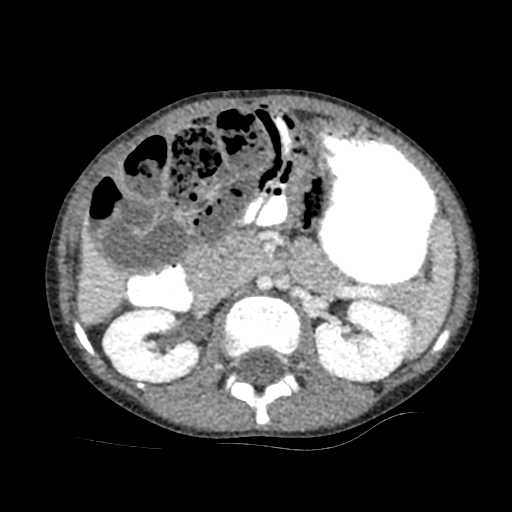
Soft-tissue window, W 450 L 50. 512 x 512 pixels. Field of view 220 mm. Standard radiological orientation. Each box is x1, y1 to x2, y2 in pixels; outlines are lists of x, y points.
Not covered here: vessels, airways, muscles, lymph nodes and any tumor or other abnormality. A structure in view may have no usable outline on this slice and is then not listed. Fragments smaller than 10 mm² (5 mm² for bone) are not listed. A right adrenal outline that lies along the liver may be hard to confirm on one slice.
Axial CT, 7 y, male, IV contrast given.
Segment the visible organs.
Vertebral canal at x1=245 y1=353 x2=279 y2=384. Liver: outline [86, 220, 88, 234, 94, 246, 103, 258, 122, 274, 124, 280, 124, 301, 103, 320, 91, 326, 82, 323, 77, 310, 82, 265, 83, 224]. The spleen is at outline [442, 218, 446, 218, 450, 223, 455, 248, 455, 272, 450, 305, 447, 315, 431, 343, 417, 357, 408, 360, 414, 339, 414, 318, 430, 283, 434, 232, 438, 221]. Stomach: outline [323, 127, 337, 128, 395, 146, 414, 163, 431, 186, 437, 201, 435, 216, 427, 239, 425, 259, 411, 278, 387, 286, 365, 284, 336, 268, 321, 250, 317, 230, 329, 200, 328, 171, 316, 146, 318, 131]. Pancreas at outline [242, 232, 253, 234, 261, 241, 261, 256, 239, 264, 219, 281, 196, 293, 192, 293, 188, 285, 187, 271, 181, 261, 187, 248, 195, 243, 209, 244, 225, 236]; outline [299, 237, 312, 240, 317, 245, 326, 261, 339, 273, 352, 281, 341, 283, 332, 293, 321, 293, 309, 289, 294, 280, 290, 273, 288, 257, 295, 240]; outline [418, 281, 424, 281, 425, 285, 412, 317, 409, 317, 402, 309, 387, 303, 382, 297, 381, 290, 383, 288]. The duodenum is at outline [266, 260, 277, 260, 282, 266, 281, 269, 278, 271, 261, 271, 253, 275, 239, 287, 213, 305, 199, 309, 194, 307, 194, 300, 197, 295, 225, 279, 241, 265, 247, 262, 260, 262]. Small bowel: x1=126 y1=261 x2=192 y2=313; outline [249, 105, 268, 105, 275, 109, 289, 133, 292, 168, 286, 192, 285, 222, 279, 227, 269, 229, 239, 231, 239, 226, 258, 194, 260, 176, 275, 157, 270, 136, 258, 116, 248, 108]. The large bowel is at outline [225, 108, 240, 108, 252, 113, 263, 127, 273, 150, 273, 157, 260, 172, 255, 195, 239, 223, 214, 239, 189, 243, 178, 259, 158, 269, 130, 272, 116, 267, 97, 246, 90, 232, 89, 202, 98, 182, 147, 137]; outline [282, 109, 317, 126, 314, 146, 325, 168, 327, 193, 317, 225, 308, 232, 292, 228, 288, 219, 288, 191, 295, 161, 290, 130, 279, 114]. Right kidney: outline [139, 308, 160, 308, 169, 310, 175, 316, 176, 326, 171, 331, 149, 336, 161, 350, 166, 351, 186, 340, 197, 347, 197, 361, 183, 377, 166, 383, 138, 381, 119, 371, 104, 353, 101, 342, 110, 323, 119, 315]. The left kidney is at outline [359, 299, 378, 302, 400, 311, 411, 326, 411, 343, 403, 361, 388, 376, 378, 381, 354, 382, 337, 377, 324, 367, 316, 351, 314, 333, 324, 322, 335, 326, 345, 337, 359, 332, 347, 317, 350, 304]. Bone at x1=75 y1=323 x2=93 y2=353; outline [253, 296, 282, 300, 294, 310, 299, 321, 299, 333, 297, 344, 292, 351, 282, 353, 268, 345, 261, 345, 251, 347, 238, 355, 229, 353, 227, 346, 234, 340, 227, 335, 226, 317, 237, 302]; outline [287, 375, 291, 375, 293, 377, 297, 388, 295, 390, 293, 389, 289, 395, 281, 395, 266, 405, 266, 413, 269, 419, 263, 424, 258, 423, 256, 420, 257, 409, 244, 400, 234, 396, 231, 393, 231, 388, 227, 387, 228, 380, 231, 376, 234, 376, 235, 382, 249, 384, 253, 390, 253, 394, 256, 397, 260, 398, 264, 395, 268, 386, 277, 383]; x1=434 y1=331 x2=448 y2=350. Body surface (skin) at outline [263, 89, 304, 90, 355, 104, 403, 132, 439, 165, 459, 193, 474, 229, 480, 264, 477, 304, 465, 338, 446, 365, 406, 401, 367, 423, 332, 435, 299, 439, 216, 439, 184, 435, 156, 425, 111, 400, 82, 374, 68, 356, 54, 329, 47, 302, 46, 260, 50, 239, 60, 208, 71, 188, 93, 159, 119, 136, 161, 108, 189, 96].